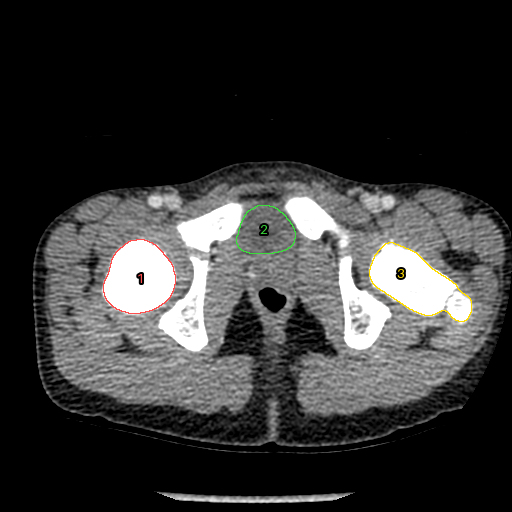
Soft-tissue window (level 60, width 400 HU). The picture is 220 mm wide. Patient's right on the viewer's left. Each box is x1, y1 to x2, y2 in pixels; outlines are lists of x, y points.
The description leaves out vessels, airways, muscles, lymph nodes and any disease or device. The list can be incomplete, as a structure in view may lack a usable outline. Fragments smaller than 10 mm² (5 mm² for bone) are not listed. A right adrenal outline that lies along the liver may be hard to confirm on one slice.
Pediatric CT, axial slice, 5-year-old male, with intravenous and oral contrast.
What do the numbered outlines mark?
1: right proximal femur
2: urinary bladder
3: left proximal femur
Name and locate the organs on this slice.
[{"structure": "right proximal femur", "location": ["outline [136, 239, 152, 242, 163, 252, 173, 266, 175, 284, 170, 297, 158, 307, 140, 313, 128, 313, 116, 309, 106, 300, 103, 283, 115, 252, 128, 241]"], "area": "7.7 cm²"},
{"structure": "urinary bladder", "location": ["outline [257, 205, 273, 206, 282, 212, 290, 221, 295, 231, 294, 242, 290, 247, 273, 253, 249, 253, 238, 247, 236, 236, 240, 223, 246, 212]"], "area": "4.3 cm²"},
{"structure": "rectum", "location": ["outline [263, 283, 282, 283, 290, 287, 294, 293, 293, 302, 287, 320, 279, 339, 276, 341, 269, 340, 262, 319, 253, 303, 254, 290, 258, 285]"], "area": "3.1 cm²"},
{"structure": "left proximal femur", "location": ["outline [388, 242, 416, 252, 433, 269, 455, 283, 471, 300, 468, 318, 458, 321, 444, 310, 424, 315, 409, 309, 377, 288, 370, 279, 369, 269, 374, 255]"], "area": "8.5 cm²"},
{"structure": "other bones", "location": ["outline [192, 254, 199, 257, 200, 260, 207, 260, 207, 265, 210, 268, 206, 274, 205, 288, 207, 290, 204, 293, 203, 300, 203, 322, 208, 341, 198, 351, 191, 351, 185, 348, 158, 327, 161, 316, 169, 311, 177, 301, 181, 300, 190, 289, 194, 275, 193, 265, 189, 258]", "outline [229, 203, 237, 204, 241, 210, 239, 223, 235, 231, 227, 239, 213, 240, 209, 244, 209, 250, 207, 252, 186, 245, 177, 229, 179, 224, 198, 218]", "outline [293, 197, 307, 197, 314, 201, 332, 219, 335, 226, 333, 228, 324, 229, 317, 239, 310, 239, 305, 236, 298, 229, 285, 206, 287, 202]", "outline [345, 256, 351, 257, 350, 269, 354, 285, 359, 290, 365, 290, 385, 305, 391, 314, 385, 320, 379, 335, 372, 343, 375, 348, 369, 346, 363, 349, 356, 349, 350, 347, 344, 340, 345, 318, 338, 272, 340, 270, 340, 261]"]},
{"structure": "skin surface", "location": ["outline [264, 160, 300, 162, 365, 182, 446, 186, 479, 198, 510, 223, 510, 304, 489, 359, 466, 399, 435, 419, 384, 437, 309, 448, 198, 442, 79, 415, 55, 403, 46, 392, 38, 370, 32, 305, 34, 257, 49, 224, 72, 205, 103, 191, 182, 182, 232, 164]"]}]